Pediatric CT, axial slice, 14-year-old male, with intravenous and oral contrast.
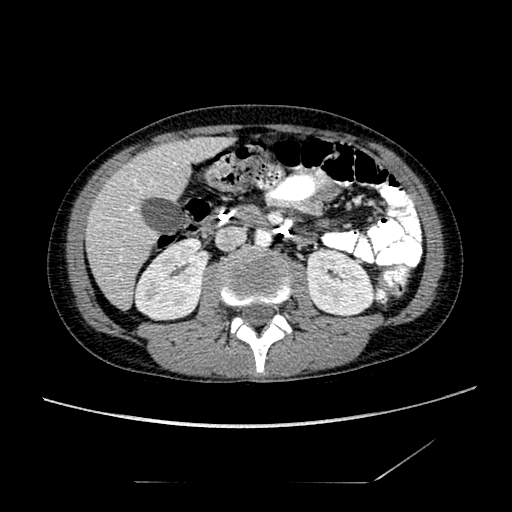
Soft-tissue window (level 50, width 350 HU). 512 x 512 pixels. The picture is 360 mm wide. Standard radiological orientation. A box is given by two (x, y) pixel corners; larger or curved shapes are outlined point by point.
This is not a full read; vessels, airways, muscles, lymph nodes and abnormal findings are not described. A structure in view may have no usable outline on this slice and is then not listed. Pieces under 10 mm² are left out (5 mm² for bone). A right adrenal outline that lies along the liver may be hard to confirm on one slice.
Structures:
- Liver: outline (197, 137) (236, 139) (211, 156) (192, 163) (189, 177) (177, 198) (149, 194) (140, 200) (139, 215) (145, 225) (156, 233) (157, 239) (135, 276) (129, 308) (120, 309) (103, 292) (89, 262) (85, 231) (94, 201) (109, 179) (134, 157) (164, 144); 49.0 cm²
- Right kidney: outline (186, 238) (198, 239) (201, 248) (208, 254) (197, 303) (190, 313) (182, 317) (168, 320) (152, 319) (139, 311) (135, 305) (134, 295) (138, 280) (157, 256); 21.5 cm²
- Gallbladder: outline (148, 197) (161, 197) (168, 199) (174, 202) (181, 209) (184, 215) (184, 222) (181, 229) (177, 233) (168, 235) (158, 232) (152, 229) (144, 221) (140, 211) (140, 207) (143, 200); 6.5 cm²
- Large intestine: outline (197, 195) (206, 197) (213, 205) (213, 210) (207, 218) (212, 228) (211, 231) (197, 236) (180, 236) (160, 251) (155, 251) (154, 249) (156, 246) (156, 241) (161, 235) (172, 237) (179, 234) (183, 230) (186, 222) (186, 215) (183, 204) (189, 198); outline (250, 138) (263, 141) (272, 156) (286, 170) (282, 181) (277, 186) (262, 192) (253, 189) (240, 195) (230, 196) (214, 191) (199, 181) (200, 169) (212, 156); outline (397, 265) (406, 265) (410, 267) (412, 273) (411, 279) (404, 293) (393, 305) (380, 308) (375, 301) (376, 278) (383, 268); 29.8 cm²
- Duodenum: outline (229, 204) (249, 206) (254, 208) (263, 216) (281, 222) (297, 224) (316, 235) (317, 238) (309, 245) (298, 245) (267, 227) (240, 222) (215, 222) (212, 218) (213, 215) (221, 207); 8.2 cm²
- Spinal canal: outline (253, 303) (261, 303) (267, 305) (272, 309) (272, 315) (266, 323) (261, 325) (252, 325) (243, 319) (243, 308)
- Small intestine: outline (299, 136) (320, 136) (354, 144) (374, 156) (401, 183) (413, 202) (421, 227) (423, 250) (415, 267) (407, 264) (373, 265) (322, 241) (323, 233) (365, 228) (383, 214) (383, 202) (373, 187) (348, 186) (319, 215) (263, 201) (261, 194) (277, 188) (287, 175) (286, 168) (271, 152) (270, 143) (274, 139); 54.9 cm²
- Left kidney: outline (322, 249) (332, 250) (346, 256) (365, 271) (372, 285) (372, 301) (365, 309) (353, 315) (337, 315) (323, 310) (314, 302) (310, 292) (307, 267) (309, 257); 16.8 cm²
- Bones: outline (224, 288) (226, 289) (226, 292) (231, 294) (238, 300) (244, 300) (251, 297) (252, 299) (248, 303) (244, 304) (230, 304) (226, 302) (221, 295) (222, 290); outline (276, 315) (281, 316) (291, 330) (288, 332) (283, 329) (282, 331) (284, 335) (270, 344) (265, 354) (263, 370) (259, 372) (256, 369) (255, 358) (251, 346) (236, 335) (238, 331) (236, 329) (232, 332) (232, 322) (234, 319) (239, 318) (242, 321) (240, 324) (241, 325) (246, 325) (254, 332) (257, 338) (260, 338) (269, 327) (273, 318); (261, 286)-(289, 303)
- Skin surface: outline (230, 104) (301, 106) (349, 118) (401, 146) (429, 172) (453, 212) (461, 239) (463, 271) (459, 292) (449, 315) (426, 342) (396, 359) (328, 377) (278, 383) (196, 383) (119, 369) (97, 358) (72, 336) (52, 300) (46, 260) (54, 219) (73, 181) (105, 149) (153, 122) (188, 110)